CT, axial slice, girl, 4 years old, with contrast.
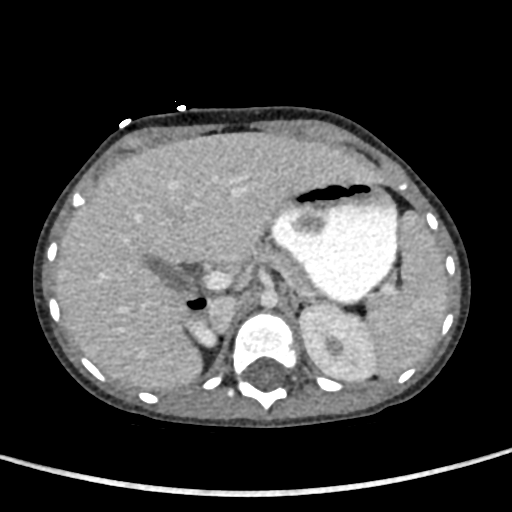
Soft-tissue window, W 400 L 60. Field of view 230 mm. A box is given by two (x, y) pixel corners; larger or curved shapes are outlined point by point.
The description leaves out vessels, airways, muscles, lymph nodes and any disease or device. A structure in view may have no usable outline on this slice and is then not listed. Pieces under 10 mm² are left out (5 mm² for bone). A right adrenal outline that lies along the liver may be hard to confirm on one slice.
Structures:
[{"structure": "spinal canal", "location": ["(247, 357)-(287, 392)"]},
{"structure": "liver", "location": ["outline (254, 132) (296, 136) (339, 146) (380, 170) (387, 181) (331, 179) (309, 183) (295, 190) (275, 208) (259, 243) (238, 272) (205, 261) (180, 262) (151, 251) (142, 251) (143, 267) (179, 299) (181, 325) (201, 355) (201, 366) (192, 382) (170, 391) (141, 389) (116, 380) (79, 347) (62, 317) (56, 264) (68, 222) (95, 183) (132, 156) (192, 138)"]},
{"structure": "gallbladder", "location": ["outline (145, 253) (159, 256) (176, 264) (188, 275) (193, 285) (193, 290) (186, 293) (178, 291) (154, 274) (145, 264) (143, 258) (143, 255)"]},
{"structure": "spleen", "location": ["outline (407, 211) (414, 211) (424, 218) (441, 250) (447, 273) (447, 310) (427, 354) (393, 377) (385, 378) (379, 373) (380, 359) (367, 315) (373, 306) (393, 297) (402, 288) (400, 225)"]},
{"structure": "stomach", "location": ["outline (326, 182) (375, 184) (392, 197) (398, 209) (395, 263) (372, 292) (350, 305) (316, 290) (304, 270) (268, 238) (272, 219) (283, 202) (302, 188)"]},
{"structure": "pancreas", "location": ["outline (263, 243) (270, 244) (283, 253) (308, 281) (313, 289) (307, 292) (298, 289) (277, 269) (257, 260) (254, 257) (254, 253)"]},
{"structure": "duodenum", "location": ["(181, 293)-(218, 349)"]},
{"structure": "left adrenal gland", "location": ["(290, 291)-(307, 311)"]},
{"structure": "left kidney", "location": ["outline (314, 304) (336, 305) (346, 312) (357, 314) (363, 320) (377, 357) (377, 368) (368, 379) (360, 382) (341, 381) (326, 375) (314, 364) (306, 350) (300, 326) (301, 312)"]},
{"structure": "skeleton", "location": ["(47, 243)-(56, 260)", "(49, 299)-(59, 320)", "(73, 193)-(84, 206)", "(82, 358)-(104, 380)", "(139, 392)-(157, 403)", "(203, 377)-(220, 389)", "outline (259, 314) (276, 316) (286, 324) (291, 332) (292, 340) (289, 348) (294, 352) (295, 362) (288, 367) (273, 357) (262, 355) (238, 373) (234, 367) (233, 357) (238, 332) (247, 320)", "outline (240, 382) (247, 382) (256, 389) (265, 393) (278, 388) (282, 388) (286, 392) (286, 395) (283, 398) (276, 399) (267, 408) (265, 408) (255, 398) (246, 396) (242, 393) (239, 388)", "(317, 377)-(341, 391)", "(398, 369)-(414, 382)", "(426, 213)-(437, 229)", "(442, 314)-(452, 333)", "(446, 256)-(454, 274)"]},
{"structure": "outer skin contour", "location": ["outline (254, 106) (316, 108) (348, 118) (387, 145) (429, 187) (455, 224) (469, 265) (469, 308) (459, 340) (441, 370) (418, 393) (379, 412) (344, 421) (273, 429) (212, 427) (159, 421) (113, 407) (87, 391) (69, 374) (40, 325) (34, 302) (33, 264) (44, 222) (69, 181) (98, 146) (123, 123) (181, 108)"]}]